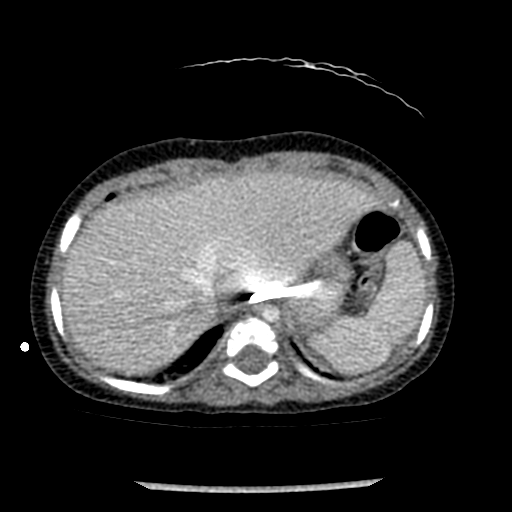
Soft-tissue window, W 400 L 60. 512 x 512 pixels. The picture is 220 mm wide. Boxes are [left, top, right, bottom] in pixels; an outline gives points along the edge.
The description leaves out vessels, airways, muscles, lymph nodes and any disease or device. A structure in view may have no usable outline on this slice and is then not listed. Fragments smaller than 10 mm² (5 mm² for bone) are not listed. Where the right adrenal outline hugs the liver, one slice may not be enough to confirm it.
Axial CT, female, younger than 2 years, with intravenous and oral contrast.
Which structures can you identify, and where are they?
| Label | Position |
|---|---|
| Liver | outline 258,171 299,171 336,176 373,189 382,201 362,211 348,230 303,274 275,285 229,293 222,302 217,319 169,362 151,369 124,372 104,368 82,355 71,342 64,324 61,277 68,252 88,222 107,204 127,196 203,177 |
| Right lung | [192, 328, 220, 357] |
| Esophagus | outline 277,285 282,286 280,298 278,299 254,303 234,312 228,311 226,309 227,299 232,294 239,292 255,291 |
| Spinal canal | outline 248,344 257,344 260,346 265,352 269,361 267,365 259,373 254,375 249,375 243,372 235,362 236,355 238,352 |
| Stomach | outline 334,248 343,251 352,267 351,281 343,299 341,311 334,320 309,333 298,332 291,327 284,315 283,288 288,282 308,273 324,254 |
| Spleen | outline 401,240 414,245 425,279 425,299 417,324 379,367 361,375 332,367 312,348 309,336 370,307 386,277 388,251 |
| Large intestine | outline 380,206 386,206 400,220 403,232 389,245 384,256 383,273 378,289 367,308 361,310 356,304 355,292 363,263 352,245 352,234 358,218 364,212 |
| Bones | [51, 289, 62, 334]; [60, 214, 80, 251]; outline 104,378 125,380 157,387 167,386 168,389 161,394 134,392 116,387 103,379; outline 274,361 277,364 277,370 272,375 257,385 253,386 237,378 227,375 223,370 228,364 232,364 244,374 256,375 263,371 271,362; outline 250,318 256,318 269,326 269,328 274,334 273,340 277,344 276,349 270,353 264,350 259,345 250,342 244,345 234,355 228,355 227,344 230,338 231,331 238,323 245,323; [300, 367, 320, 379]; [416, 304, 432, 343]; [417, 229, 430, 259] |
| Skin surface | outline 288,131 327,134 367,150 402,178 432,214 446,243 454,277 454,303 449,328 432,363 403,388 379,401 296,415 143,411 101,403 67,386 35,346 30,316 30,284 42,239 69,193 108,159 143,144 180,137 238,139 |